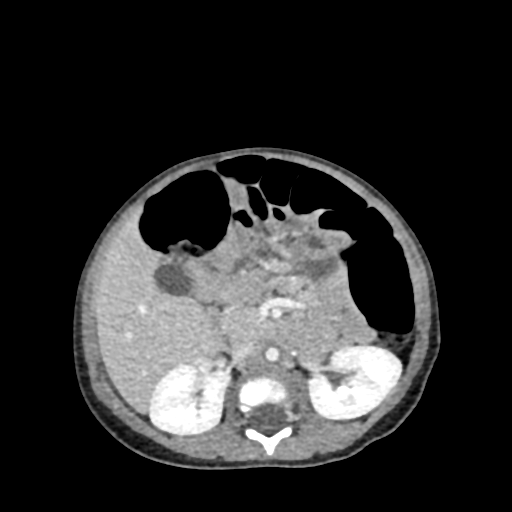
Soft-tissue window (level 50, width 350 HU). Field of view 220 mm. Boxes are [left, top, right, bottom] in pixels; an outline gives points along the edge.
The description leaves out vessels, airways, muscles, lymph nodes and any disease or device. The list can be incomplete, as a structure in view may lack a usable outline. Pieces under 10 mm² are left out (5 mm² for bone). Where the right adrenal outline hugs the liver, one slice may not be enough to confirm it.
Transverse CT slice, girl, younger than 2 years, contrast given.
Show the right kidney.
Outline 200,358 224,358 229,367 230,377 218,423 208,431 193,435 176,435 157,427 148,414 154,386 173,366 188,364; area 9.2 cm².
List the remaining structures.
Liver: outline 133,218 140,242 158,256 151,270 154,287 165,296 192,298 199,302 212,334 226,346 226,350 218,355 199,356 169,366 153,384 145,414 134,409 112,383 102,361 97,335 97,301 104,272 118,240; area 22.4 cm²
Large bowel: outline 200,167 212,168 229,192 232,210 225,239 215,250 195,259 177,260 162,256 146,246 140,237 136,221 140,206 150,194 170,180; outline 373,231 385,232 399,241 411,275 415,301 414,335 400,351 376,342 347,286 347,253 360,237; area 24.1 cm²
Gallbladder: [153, 260, 195, 297]; area 2.3 cm²
Small bowel: outline 245,153 278,156 325,170 362,194 393,225 393,233 380,229 365,231 351,243 344,256 345,288 371,335 370,342 334,347 336,333 331,325 314,317 297,315 297,311 313,297 314,287 295,275 280,253 267,255 258,261 268,273 259,305 222,307 206,304 195,297 197,280 186,264 213,254 225,243 233,216 230,188 214,164 229,156; area 37.3 cm²
Duodenum: outline 211,305 216,306 220,309 226,325 234,334 234,338 232,341 227,343 217,337 213,332 206,313 207,307; [273, 317, 334, 361]; area 4.9 cm²
Pancreas: [226, 306, 272, 340]; area 2.0 cm²
Vertebral canal: [250, 404, 285, 434]
Left kidney: outline 352,345 374,346 389,351 399,360 401,373 382,401 370,411 346,419 322,416 312,405 308,380 313,376 324,375 334,390 342,385 351,373 333,368 329,359 334,351; area 8.8 cm²
Bone: [240, 379, 283, 409]; [247, 428, 290, 452]
Body surface (skin): outline 245,148 294,150 327,160 354,174 405,223 419,243 433,276 439,312 439,347 417,404 390,433 360,451 330,463 309,467 192,469 155,461 123,445 100,424 84,400 76,377 72,351 74,298 84,263 102,229 123,204 169,168 193,158